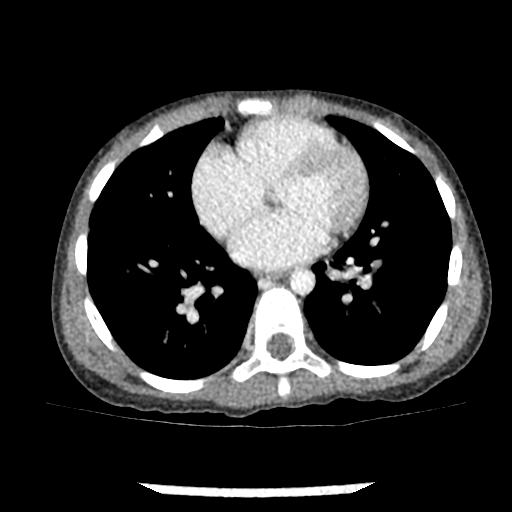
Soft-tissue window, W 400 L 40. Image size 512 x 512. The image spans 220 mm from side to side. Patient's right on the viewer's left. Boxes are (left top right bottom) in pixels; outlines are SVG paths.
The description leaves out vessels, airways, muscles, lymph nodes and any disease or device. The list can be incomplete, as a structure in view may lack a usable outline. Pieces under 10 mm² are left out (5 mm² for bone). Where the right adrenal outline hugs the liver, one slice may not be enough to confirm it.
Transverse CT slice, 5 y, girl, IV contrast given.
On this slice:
Right lung at outline M214 118L221 119L223 124L201 150L193 166L189 181L191 204L199 225L234 266L249 274L257 292L239 347L224 365L200 377H165L139 365L122 348L90 292V217L104 187L130 155L175 130Z with a hole M149 257L160 263L154 271L160 279L158 283L133 262L135 259L146 265Z with a hole M198 279L207 286L221 279L224 287V294L215 301L206 293L196 303L200 320L208 329L205 335L201 324L190 326L173 310L181 300L179 288Z. The right nipple region is at (116 128 130 140). Heart at outline M280 114L306 118L340 133L363 165L367 200L355 230L328 254L296 267L252 269L237 264L200 221L192 182L198 160L216 137L252 120Z. Esophagus at (255 272 284 281). Spinal canal: (266 333 293 359). Left lung at outline M333 118L362 124L414 156L431 177L449 220L451 248L443 297L415 344L404 355L388 363H351L334 356L316 338L304 310L306 299L318 281L313 268L318 263L323 265V275L330 282L348 287L353 281L360 290L368 293L384 265L380 257H374L367 266L358 264L352 255L337 260V252L358 231L366 215L370 201V175L350 138L330 122Z with a hole M371 227L378 231L382 239L374 248L368 250L367 241Z with a hole M348 287L354 292V301L350 316L345 318V307L339 297Z with a hole M372 293L382 309L381 315L369 300Z. The left nipple region is at (385 115 405 130). Bones: (75 235 87 273); outline M86 299H88L92 303L105 324L111 337L110 342L113 347L112 349L109 348L100 339L92 327L84 306V302Z; (89 162 113 200); (141 125 162 144); outline M142 373H148L161 378L172 380H202V386L196 390L183 393L165 392L148 383L142 377Z; outline M282 287L289 291L297 302L305 345L329 366L330 371L327 375L320 377L304 367L283 373L261 370L243 381H238L233 377L234 371L254 352L257 305L265 292Z with a hole M279 331L289 334L294 339L295 346V350L283 361L271 357L265 348L267 339Z; (238 100 271 113); (278 378 289 395); (339 362 398 378); outline M375 123H378L386 127L398 135L406 142L413 151H410L392 141L374 125Z; (422 304 447 349); (436 177 455 217); (448 246 462 285). The skin surface is at outline M288 88L340 94L385 108L420 129L446 157L473 213L490 275L489 319L477 350L456 373L421 395L404 401L342 400L275 409L246 417H224L144 412L101 400L69 368L60 351L52 321L51 288L58 241L82 174L101 148L120 130L160 106L214 91Z.